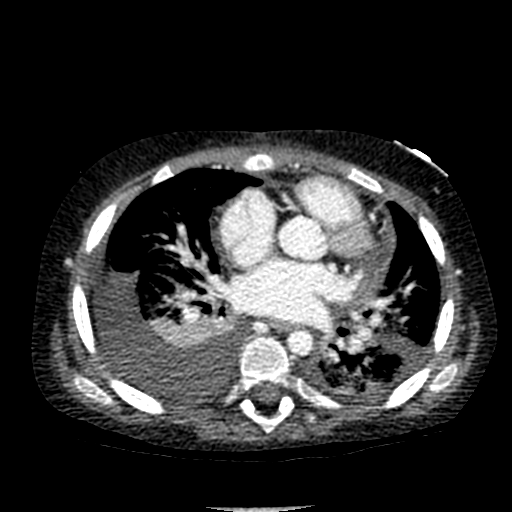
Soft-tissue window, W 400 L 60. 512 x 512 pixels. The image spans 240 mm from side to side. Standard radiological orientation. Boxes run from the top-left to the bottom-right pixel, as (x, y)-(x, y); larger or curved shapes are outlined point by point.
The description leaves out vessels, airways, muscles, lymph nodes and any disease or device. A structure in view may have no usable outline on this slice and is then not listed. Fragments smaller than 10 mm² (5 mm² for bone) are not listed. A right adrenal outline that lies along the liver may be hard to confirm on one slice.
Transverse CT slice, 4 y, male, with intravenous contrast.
On this slice:
The vertebral canal is at (252, 383)-(280, 404). The right lung is at outline (202, 167) (243, 173) (260, 183) (244, 187) (213, 208) (209, 217) (212, 253) (198, 240) (191, 240) (186, 226) (178, 223) (173, 239) (161, 247) (184, 269) (195, 274) (188, 281) (172, 279) (166, 290) (141, 293) (136, 271) (118, 271) (110, 263) (107, 248) (112, 230) (141, 193) (181, 172). Left lung at (365, 351)-(401, 381); outline (391, 201) (414, 217) (441, 275) (441, 305) (433, 334) (425, 345) (417, 345) (399, 333) (392, 300) (382, 292) (395, 245) (387, 208). Heart: outline (297, 173) (328, 174) (361, 188) (382, 204) (392, 223) (391, 259) (379, 287) (363, 304) (338, 317) (296, 320) (259, 311) (238, 293) (217, 250) (216, 219) (227, 201) (262, 182). Esophagus: (269, 318)-(293, 333). The bone is at outline (77, 287) (83, 293) (86, 302) (93, 340) (92, 351) (88, 349) (82, 340) (74, 318) (72, 306) (73, 295) (74, 290); outline (77, 378) (86, 378) (90, 382) (95, 384) (111, 400) (108, 403) (101, 405) (98, 402) (86, 397) (78, 389) (75, 383); outline (109, 206) (114, 206) (111, 221) (98, 242) (88, 250) (86, 248) (86, 242) (90, 230) (98, 216); outline (115, 380) (122, 382) (152, 398) (159, 405) (161, 411) (158, 413) (148, 412) (139, 409) (127, 402) (120, 396) (112, 386) (112, 382); (153, 166)-(172, 182); (227, 387)-(237, 401); (241, 338)-(288, 389); outline (285, 397) (288, 397) (291, 400) (293, 406) (288, 414) (276, 425) (272, 431) (265, 431) (256, 421) (246, 414) (241, 407) (242, 402) (248, 400) (253, 405) (253, 410) (256, 415) (267, 420) (270, 420) (276, 418) (281, 414) (279, 408) (280, 403) (282, 399); (245, 154)-(271, 169); outline (298, 380) (301, 380) (302, 382) (314, 388) (319, 394) (333, 402) (335, 405) (315, 405) (313, 402) (303, 399) (296, 384); (306, 414)-(315, 423); (349, 169)-(380, 191); outline (422, 370) (427, 370) (427, 377) (421, 386) (402, 403) (391, 407) (387, 406) (394, 391) (403, 382); outline (421, 218) (425, 219) (430, 223) (437, 232) (443, 247) (443, 262) (440, 262) (438, 260) (430, 248) (420, 226); (430, 364)-(456, 390); outline (448, 301) (451, 301) (453, 305) (453, 317) (451, 326) (445, 343) (439, 350) (437, 350) (434, 337) (438, 327) (438, 321) (442, 308). The body surface (skin) is at outline (307, 128) (355, 131) (409, 146) (431, 159) (444, 172) (459, 196) (483, 259) (496, 317) (493, 348) (460, 408) (442, 423) (384, 439) (226, 453) (150, 445) (76, 419) (52, 405) (42, 393) (32, 366) (34, 302) (46, 235) (62, 200) (77, 179) (113, 150) (161, 133).